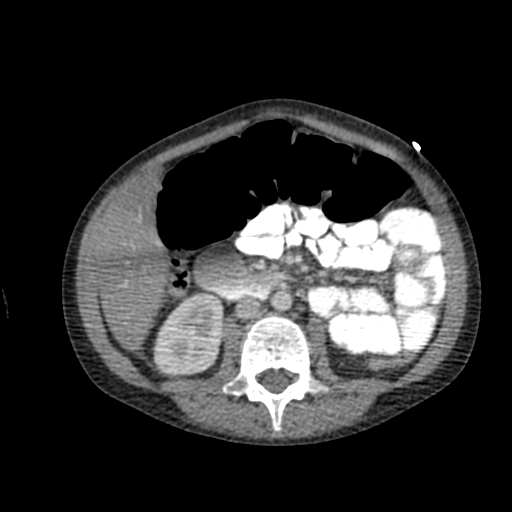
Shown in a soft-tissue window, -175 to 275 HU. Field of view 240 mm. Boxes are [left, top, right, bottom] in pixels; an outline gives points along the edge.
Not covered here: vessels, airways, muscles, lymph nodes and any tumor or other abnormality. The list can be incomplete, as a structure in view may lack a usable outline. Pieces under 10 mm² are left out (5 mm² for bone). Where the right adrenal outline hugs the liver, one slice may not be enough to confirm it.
Axial CT, 5 y, male, IV and oral contrast given.
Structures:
Liver at outline 158,164 165,164 165,171 153,201 151,226 165,252 167,274 161,303 145,337 138,348 130,350 116,340 104,315 97,281 98,262 106,226 117,201 140,175. The large intestine is at outline 265,119 313,128 390,158 410,177 428,206 403,203 361,219 339,222 330,218 318,203 309,204 283,195 263,205 231,237 196,255 191,264 188,294 180,300 171,299 166,293 170,257 154,220 155,203 164,177 190,156; outline 406,349 413,350 415,352 415,355 413,359 405,367 397,371 381,372 371,368 368,364 369,360 374,356 389,355. Right kidney: outline 199,293 212,294 221,302 222,329 217,357 202,371 170,375 159,369 154,362 156,336 169,314 183,301. Duodenum: outline 215,246 231,248 253,270 262,272 284,270 293,272 297,278 293,282 276,282 266,299 249,294 235,300 221,297 199,287 195,283 192,273 196,259 205,250. The small intestine is at outline 284,198 302,205 317,206 327,218 339,224 383,217 402,207 420,208 432,214 445,257 445,295 439,324 425,347 371,355 352,355 342,351 332,337 330,326 313,311 308,301 308,290 312,286 337,285 326,267 296,247 271,262 247,257 236,248 235,239 240,231 265,207. Bones: outline 272,316 287,319 299,328 308,348 309,376 326,388 324,392 315,394 306,391 301,399 292,398 284,406 278,430 274,428 273,419 263,402 252,401 247,395 236,399 224,391 225,386 240,373 243,344 252,326 with a hole 268,367 284,367 300,376 280,394 273,394 254,377. The skin surface is at outline 269,99 294,99 327,106 371,122 416,147 455,195 471,231 479,266 479,324 471,353 458,375 431,397 387,421 352,435 312,444 254,445 207,437 166,424 115,399 99,388 82,367 67,332 62,306 62,273 70,236 86,204 103,182 123,163 155,142 225,110.